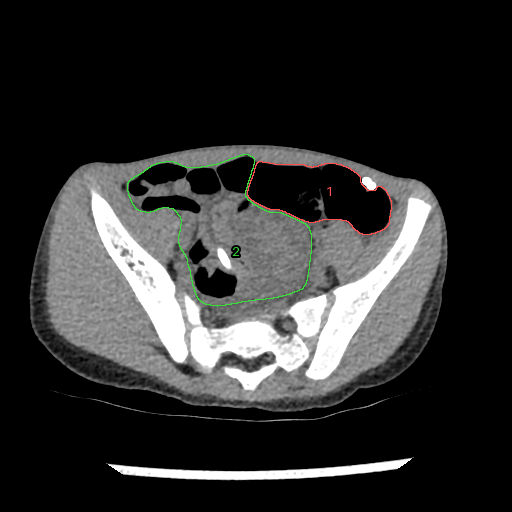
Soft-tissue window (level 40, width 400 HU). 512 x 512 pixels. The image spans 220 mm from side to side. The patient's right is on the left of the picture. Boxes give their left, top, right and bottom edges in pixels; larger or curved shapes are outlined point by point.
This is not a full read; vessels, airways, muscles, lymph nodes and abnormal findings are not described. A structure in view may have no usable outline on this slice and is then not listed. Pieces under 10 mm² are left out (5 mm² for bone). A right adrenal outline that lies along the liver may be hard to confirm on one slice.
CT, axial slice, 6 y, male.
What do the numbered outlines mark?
1: large intestine
2: small intestine
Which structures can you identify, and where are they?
[{"structure": "small intestine", "location": ["outline (242, 154) (254, 158) (245, 191) (247, 198) (267, 211) (281, 212) (309, 227) (311, 253) (307, 280) (302, 289) (278, 297) (217, 306) (205, 304) (195, 294) (187, 259) (178, 243) (180, 217) (167, 207) (150, 212) (136, 209) (128, 195) (127, 183) (159, 162) (173, 161) (186, 167) (200, 167)"]},
{"structure": "large intestine", "location": ["outline (258, 161) (312, 167) (324, 163) (346, 166) (360, 176) (361, 183) (368, 190) (377, 186) (386, 190) (391, 200) (389, 223) (380, 231) (362, 234) (345, 220) (308, 222) (281, 210) (266, 208) (247, 195)"]},
{"structure": "bones", "location": ["outline (94, 194) (109, 205) (129, 235) (166, 271) (174, 287) (174, 297) (183, 312) (186, 342) (194, 327) (185, 312) (187, 298) (196, 306) (199, 321) (209, 332) (243, 322) (260, 322) (278, 336) (290, 338) (298, 334) (298, 324) (290, 312) (291, 308) (299, 302) (323, 296) (325, 307) (320, 317) (323, 326) (334, 304) (336, 289) (367, 275) (392, 248) (406, 219) (409, 200) (416, 198) (425, 202) (429, 211) (413, 249) (380, 292) (328, 375) (315, 379) (307, 374) (318, 344) (317, 332) (301, 338) (307, 356) (299, 365) (292, 369) (277, 366) (253, 388) (247, 389) (227, 370) (232, 368) (252, 373) (274, 364) (275, 355) (264, 351) (244, 356) (226, 350) (211, 366) (203, 365) (190, 353) (181, 361) (176, 360) (100, 237) (92, 212)"]},
{"structure": "skin surface", "location": ["outline (214, 146) (287, 148) (326, 154) (376, 172) (414, 180) (431, 192) (445, 222) (445, 279) (433, 330) (423, 350) (404, 371) (329, 407) (295, 413) (270, 413) (198, 407) (155, 393) (103, 385) (75, 373) (44, 346) (30, 317) (30, 278) (44, 223) (64, 183) (80, 168) (98, 162) (137, 162)"]}]